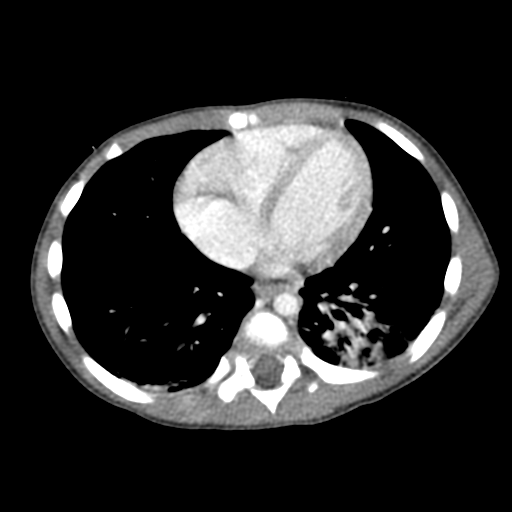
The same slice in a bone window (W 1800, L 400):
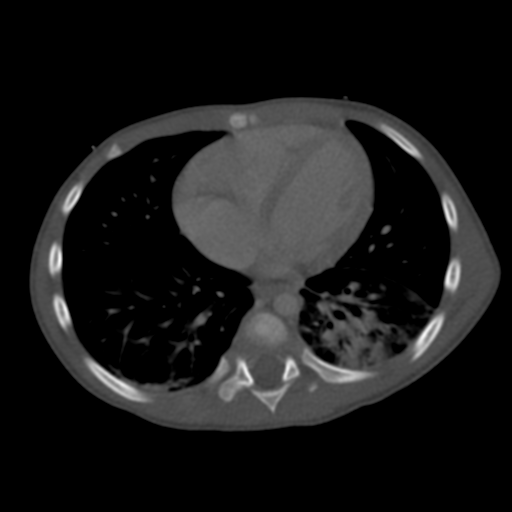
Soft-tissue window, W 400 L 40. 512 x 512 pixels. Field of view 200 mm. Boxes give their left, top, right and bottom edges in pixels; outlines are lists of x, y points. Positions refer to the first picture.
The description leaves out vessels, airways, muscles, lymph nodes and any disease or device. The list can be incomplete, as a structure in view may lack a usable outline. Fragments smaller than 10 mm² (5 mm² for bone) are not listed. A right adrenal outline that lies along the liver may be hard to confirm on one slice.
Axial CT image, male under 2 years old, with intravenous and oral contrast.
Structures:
Spinal canal: left=252, top=351, right=283, bottom=386. Right lung: outline (194, 130) (215, 130) (223, 134) (194, 153) (175, 178) (171, 189) (173, 217) (179, 232) (199, 253) (250, 280) (248, 287) (253, 303) (241, 318) (215, 368) (203, 380) (191, 384) (187, 377) (183, 377) (162, 383) (140, 383) (125, 377) (117, 369) (113, 373) (99, 363) (76, 334) (62, 285) (64, 228) (86, 185) (107, 162) (146, 140) with a hole (206, 310) (212, 314) (203, 325) (192, 329) (190, 325) (194, 318). Left lung: outline (349, 120) (362, 122) (384, 134) (424, 168) (439, 194) (449, 230) (450, 252) (439, 304) (418, 333) (407, 339) (398, 353) (391, 354) (386, 350) (381, 335) (375, 339) (370, 336) (374, 330) (386, 334) (389, 326) (354, 295) (358, 287) (355, 282) (348, 286) (350, 293) (335, 298) (362, 306) (361, 317) (327, 299) (327, 292) (321, 293) (317, 308) (333, 324) (320, 335) (323, 343) (337, 357) (331, 363) (318, 356) (300, 334) (298, 321) (304, 305) (300, 292) (309, 277) (332, 267) (344, 254) (360, 234) (373, 209) (370, 162) (346, 127); left=331, top=310, right=344, bottom=319. Heart: outline (290, 124) (316, 124) (347, 132) (354, 138) (370, 169) (372, 208) (360, 231) (330, 266) (310, 274) (290, 269) (261, 279) (215, 261) (188, 239) (176, 219) (174, 189) (190, 161) (208, 146) (228, 136) (234, 138) (246, 130). Esophagus at left=256, top=283, right=277, bottom=299. Bones: left=47, top=241, right=61, bottom=276; left=52, top=293, right=70, bottom=330; left=60, top=181, right=83, bottom=215; outline (85, 357) (90, 358) (118, 379) (131, 384) (140, 391) (147, 394) (152, 400) (149, 402) (137, 402) (126, 399) (115, 393) (104, 385) (87, 368) (84, 363); left=106, top=144, right=121, bottom=158; left=209, top=357, right=229, bottom=383; outline (237, 356) (245, 358) (254, 380) (252, 387) (260, 391) (274, 390) (282, 386) (283, 382) (281, 376) (284, 370) (283, 361) (287, 356) (291, 356) (295, 360) (300, 374) (292, 381) (276, 404) (273, 412) (257, 398) (249, 388) (246, 387) (239, 390) (230, 401) (224, 401) (219, 396) (218, 389) (220, 385) (236, 370) (235, 359); left=228, top=112, right=257, bottom=129; left=246, top=312, right=287, bottom=345; outline (304, 347) (306, 347) (317, 358) (328, 364) (354, 370) (365, 370) (373, 372) (375, 374) (371, 377) (356, 382) (327, 382) (302, 361) (301, 354) (302, 349); outline (380, 123) (384, 123) (393, 128) (410, 141) (420, 152) (422, 158) (420, 159) (412, 155) (401, 147) (380, 129) (378, 126) (378, 124); outline (440, 312) (444, 313) (444, 320) (438, 334) (428, 348) (417, 359) (412, 361) (412, 354) (410, 352) (412, 345) (431, 319); left=442, top=193, right=458, bottom=231; left=445, top=257, right=461, bottom=293. Skin surface at outline (281, 98) (336, 99) (364, 106) (401, 122) (428, 144) (469, 200) (493, 249) (498, 276) (487, 307) (466, 335) (415, 380) (381, 399) (318, 423) (253, 430) (187, 429) (151, 421) (102, 399) (82, 384) (59, 358) (40, 326) (32, 301) (34, 250) (56, 198) (104, 144) (127, 129) (183, 110).